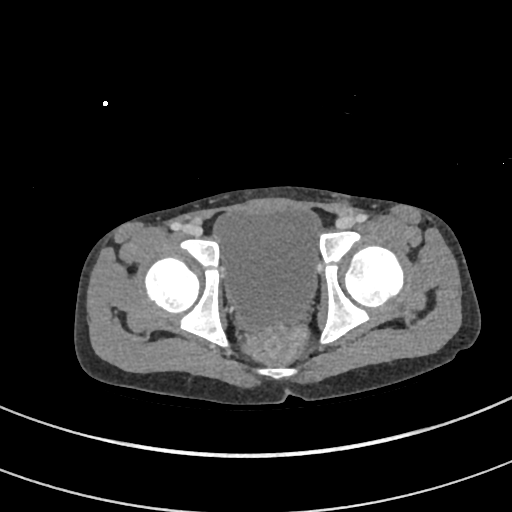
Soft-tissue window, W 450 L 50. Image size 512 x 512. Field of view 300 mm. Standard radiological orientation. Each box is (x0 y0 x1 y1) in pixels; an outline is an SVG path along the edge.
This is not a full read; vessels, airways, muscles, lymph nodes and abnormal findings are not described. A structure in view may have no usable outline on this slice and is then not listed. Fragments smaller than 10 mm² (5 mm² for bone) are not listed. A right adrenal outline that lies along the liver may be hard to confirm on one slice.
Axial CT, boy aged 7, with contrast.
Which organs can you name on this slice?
Right femoral head, urinary bladder, rectum and left femoral head.
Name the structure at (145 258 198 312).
Right femoral head.
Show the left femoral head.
Outline M368 247H380L388 250L399 262L403 275L400 290L376 306L365 305L357 301L348 291L345 281L346 272L354 256Z; 9.2 cm².
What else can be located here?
- Urinary bladder: outline M292 207L312 211L320 222L313 295L295 322L246 327L241 323L226 287L224 263L213 232L215 222L227 212H269Z; 35.6 cm²
- Rectum: (244 324 307 366); 7.1 cm²
- Other bones: (180 240 219 267); outline M208 269H215L218 273V314L221 328L227 342V345L225 346L182 329L180 326L182 318L197 305L203 295L206 285L205 272Z; (259 368 294 377); (319 232 359 263); outline M328 265L337 266L336 276L340 289L356 307L362 309L367 314L368 319L348 330L336 339L323 343L321 338L328 315V288L325 275V268Z
- Skin surface: outline M271 186L318 188L390 200L421 208L441 219L459 243L475 291L480 326L474 341L444 365L399 383L343 397L290 399L268 405H229L169 397L108 385L91 377L76 355L74 317L80 275L94 246L111 230L138 216L223 192Z